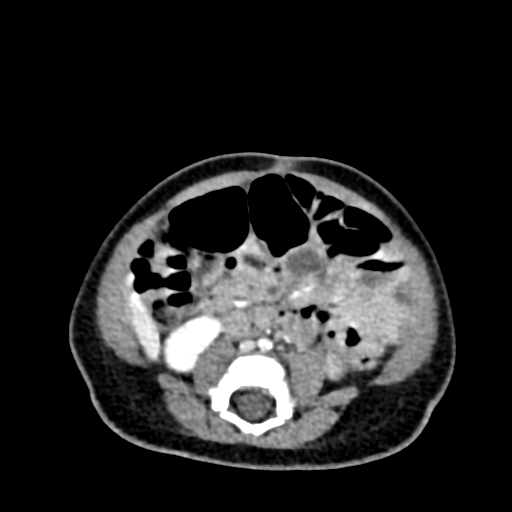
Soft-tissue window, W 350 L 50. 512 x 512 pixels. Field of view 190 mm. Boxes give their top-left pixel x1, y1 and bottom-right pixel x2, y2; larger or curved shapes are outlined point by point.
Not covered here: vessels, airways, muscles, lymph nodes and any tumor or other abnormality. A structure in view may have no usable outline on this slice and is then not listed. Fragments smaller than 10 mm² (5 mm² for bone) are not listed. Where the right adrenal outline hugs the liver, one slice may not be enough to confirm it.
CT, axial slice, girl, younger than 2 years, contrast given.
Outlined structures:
- Liver: outline [130, 291, 132, 291, 141, 300, 157, 331, 159, 338, 159, 353, 157, 358, 154, 360, 149, 360, 144, 355, 135, 336, 130, 316]; 1.7 cm²
- Small intestine: outline [285, 171, 299, 175, 333, 196, 373, 214, 391, 229, 401, 245, 410, 273, 411, 312, 399, 340, 386, 354, 379, 356, 335, 350, 319, 343, 295, 349, 269, 335, 234, 340, 218, 318, 201, 310, 194, 251, 216, 256, 236, 254, 253, 236, 265, 253, 274, 262, 279, 262, 314, 239, 314, 220, 292, 191, 283, 173]; 32.5 cm²
- Large intestine: outline [270, 171, 283, 176, 310, 217, 313, 237, 303, 247, 277, 260, 268, 254, 254, 234, 241, 249, 228, 254, 202, 251, 188, 244, 193, 259, 199, 312, 175, 326, 162, 339, 145, 303, 126, 280, 126, 267, 134, 247, 147, 231, 165, 227, 162, 222, 164, 214, 176, 204]; x1=337 y1=353 x2=379 y2=372; 20.2 cm²
- Right kidney: outline [198, 316, 206, 316, 215, 319, 219, 323, 221, 329, 201, 352, 195, 364, 190, 369, 186, 371, 173, 369, 166, 363, 164, 358, 165, 341, 174, 330]; 2.8 cm²
- Left kidney: x1=323 y1=353 x2=345 y2=379
- Bones: outline [252, 355, 271, 358, 280, 365, 283, 370, 282, 380, 286, 385, 289, 401, 292, 404, 291, 415, 283, 423, 257, 435, 251, 432, 246, 433, 235, 423, 221, 417, 220, 412, 212, 408, 212, 396, 209, 392, 218, 386, 235, 360, 242, 356] with a hole [243, 385, 268, 388, 276, 398, 277, 416, 261, 424, 249, 424, 228, 412, 226, 408, 230, 394]
- Skin surface: outline [234, 152, 323, 158, 355, 168, 378, 182, 403, 205, 433, 247, 453, 310, 455, 365, 448, 388, 427, 424, 402, 449, 375, 461, 339, 469, 266, 471, 228, 467, 135, 445, 108, 427, 92, 404, 70, 349, 68, 325, 76, 291, 96, 249, 118, 219, 153, 186, 195, 162]